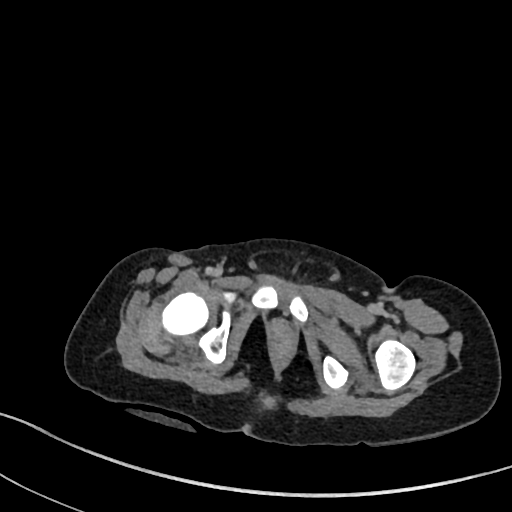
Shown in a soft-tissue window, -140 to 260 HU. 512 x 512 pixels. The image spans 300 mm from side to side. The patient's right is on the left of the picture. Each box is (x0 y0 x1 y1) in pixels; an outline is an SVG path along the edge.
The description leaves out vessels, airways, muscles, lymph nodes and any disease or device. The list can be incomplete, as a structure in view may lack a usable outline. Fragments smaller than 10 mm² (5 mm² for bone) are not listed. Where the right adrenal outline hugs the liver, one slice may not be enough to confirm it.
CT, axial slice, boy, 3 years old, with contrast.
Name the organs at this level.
Rectum, prostate, right proximal femur and left proximal femur.
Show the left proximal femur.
Outline M390 339L397 340L407 347L415 359V368L411 377L403 385L393 390H388L382 385L375 360V352L379 345L383 341Z; about 5.4 cm² on this slice.
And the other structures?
Rectum: outline M284 335L293 338L295 343L294 352L286 362H277L274 359L271 352L270 341L275 336Z; about 2.0 cm² on this slice
Prostate: (270 317 289 332)
Right proximal femur: outline M184 292H193L200 296L207 305L209 316L206 323L198 330L186 335H173L166 331L162 326V312L174 297Z; about 5.6 cm² on this slice
Other bones: outline M225 313H227L229 316V330L225 342V356L220 362L215 363L206 356L205 352L200 346V339L211 329L217 328L221 325Z; outline M264 287H271L275 291L277 296V303L275 306L259 307L253 303L252 299L254 295L261 288Z; (290 298 307 320); outline M327 357H330L338 362L347 373V378L345 382L339 387L330 386L324 378V360Z
Outer skin contour: outline M256 239L300 240L339 253L371 269L389 289L412 276H429L462 290L483 311L497 343L501 380L493 405L471 425L430 439L379 446L290 447L237 433L211 431L186 414L160 406L140 402H106L70 378L64 362L70 332L100 282L119 261L146 248L183 250Z